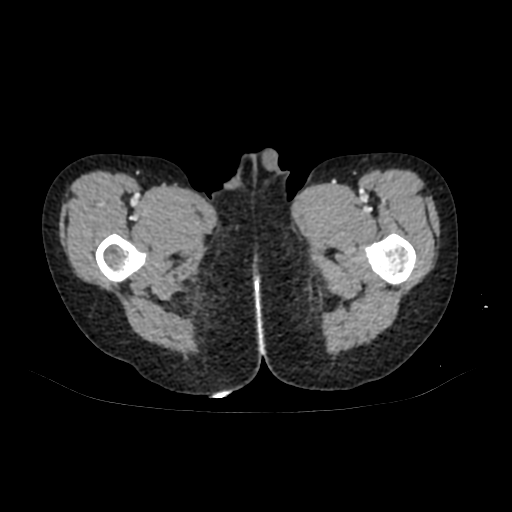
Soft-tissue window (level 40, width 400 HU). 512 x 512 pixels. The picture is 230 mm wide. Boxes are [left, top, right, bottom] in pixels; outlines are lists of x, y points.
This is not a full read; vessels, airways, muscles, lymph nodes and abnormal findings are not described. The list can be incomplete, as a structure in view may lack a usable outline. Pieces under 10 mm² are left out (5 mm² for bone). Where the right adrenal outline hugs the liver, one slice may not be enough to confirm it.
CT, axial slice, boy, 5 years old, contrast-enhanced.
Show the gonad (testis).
At [262, 149, 276, 169].
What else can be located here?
Bones: [95, 233, 145, 281]; [365, 233, 416, 283]
Skin surface: outline 266,146 279,153 277,160 288,177 296,182 320,164 352,154 407,154 434,168 451,194 457,222 457,266 448,303 428,337 402,364 388,374 357,387 314,390 261,374 236,391 219,397 189,395 164,388 97,347 72,318 54,283 44,250 42,217 47,194 58,175 72,163 87,156 111,153 160,158 176,166 196,186 211,189 224,182 245,157